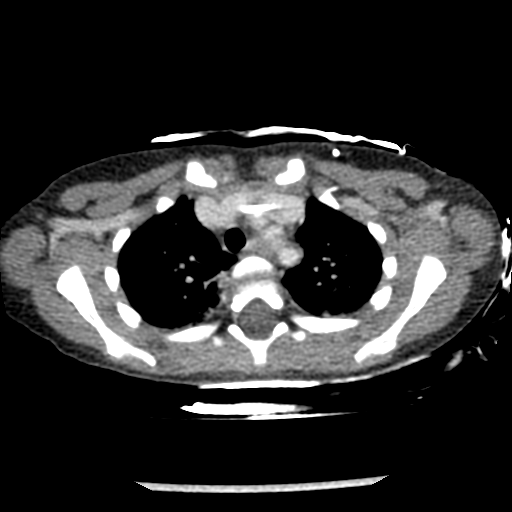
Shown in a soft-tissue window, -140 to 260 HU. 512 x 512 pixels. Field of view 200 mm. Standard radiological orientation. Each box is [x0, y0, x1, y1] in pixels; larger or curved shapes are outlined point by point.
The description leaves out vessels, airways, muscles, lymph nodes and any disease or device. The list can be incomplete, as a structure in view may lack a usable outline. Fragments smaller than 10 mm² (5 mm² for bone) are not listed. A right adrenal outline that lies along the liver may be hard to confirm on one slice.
CT, axial slice, boy, younger than 2 years, with intravenous and oral contrast.
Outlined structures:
- Spinal canal: outline 257,299 262,300 273,311 275,315 275,323 273,328 267,335 260,339 255,339 247,335 238,322 238,318 242,310 251,301
- Right lung: outline 181,198 191,204 196,220 213,236 220,249 231,256 232,261 201,282 204,290 213,287 214,304 198,310 185,321 158,325 147,320 128,297 120,276 120,254 136,231 169,210
- Left lung: outline 312,198 363,226 379,250 379,277 369,296 354,307 307,309 296,301 284,283 286,274 304,259 298,232
- Esophagus: [250, 237, 268, 255]
- Bones: outline 74,265 80,269 94,307 104,324 129,344 152,356 155,360 152,366 139,357 132,355 123,355 119,358 111,355 107,351 106,344 96,328 83,317 71,301 58,291 56,286 59,277 64,271; [104, 266, 118, 291]; [112, 228, 129, 251]; [117, 301, 140, 328]; [156, 198, 171, 210]; [168, 325, 215, 342]; [186, 161, 216, 187]; outline 281,322 283,322 287,326 287,331 277,336 268,345 265,351 266,360 263,364 254,363 254,358 249,348 232,335 228,330 229,326 234,324 241,330 248,339 262,341 268,339 272,335 274,328; outline 261,280 270,280 276,285 277,292 282,300 281,307 277,309 273,308 260,297 255,297 246,303 239,311 234,311 230,306 234,295 238,292 238,288 252,281 258,282; [232, 256, 272, 278]; [275, 161, 303, 182]; [292, 331, 305, 340]; outline 298,316 315,318 352,319 357,320 357,323 352,327 348,327 339,331 327,333 311,332 301,327 294,320 294,318; [320, 188, 339, 208]; outline 426,255 433,256 440,261 446,272 445,278 430,294 423,306 403,325 397,334 395,346 392,349 383,354 370,354 358,362 354,357 355,354 366,343 385,332 407,307 412,296 417,271 422,259; [368, 222, 386, 243]; [370, 285, 391, 310]; [382, 256, 396, 278]
- Skin surface: outline 286,141 342,141 384,148 418,158 473,184 497,214 505,259 505,269 488,304 429,356 389,373 340,383 255,379 189,385 141,379 66,355 8,314 0,271 4,223 63,174 108,156 141,150 194,144 251,147